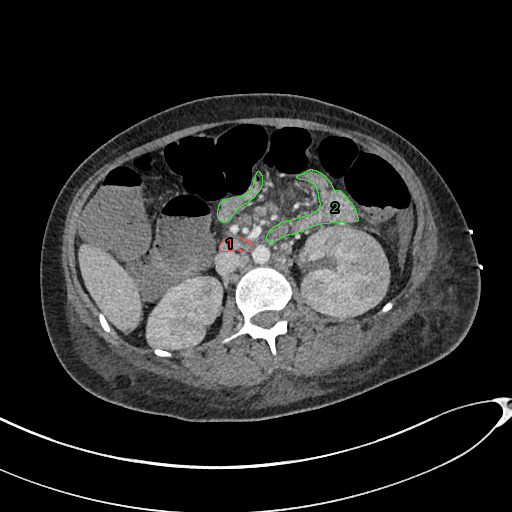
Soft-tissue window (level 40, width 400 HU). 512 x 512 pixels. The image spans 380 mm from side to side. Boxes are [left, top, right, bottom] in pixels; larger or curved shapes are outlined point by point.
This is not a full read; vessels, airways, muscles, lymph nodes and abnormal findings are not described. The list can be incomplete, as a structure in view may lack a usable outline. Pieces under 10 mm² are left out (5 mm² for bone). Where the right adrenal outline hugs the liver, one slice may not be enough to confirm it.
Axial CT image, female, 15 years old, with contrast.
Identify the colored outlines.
1: duodenum
2: small intestine
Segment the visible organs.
| Label | Position |
|---|---|
| Spinal canal | outline 263,310 272,311 275,314 276,318 275,323 267,328 258,326 254,322 255,315 |
| Liver | outline 82,243 99,248 111,255 135,284 141,298 142,312 136,326 128,333 123,333 115,326 90,295 82,278 78,261 78,249 |
| Duodenum | outline 227,237 239,237 248,240 253,244 253,249 251,251 242,251 236,249 220,251 219,245 223,239 |
| Small intestine | outline 257,171 259,171 262,175 262,185 259,191 253,198 239,207 229,220 225,222 220,221 217,217 217,209 219,203 224,199 242,196 246,194 253,184 254,177; outline 309,169 322,173 335,190 340,190 346,196 354,206 358,220 322,223 269,242 266,239 266,235 272,227 280,222 310,214 319,207 320,203 315,185 310,181 296,177 |
| Large intestine | outline 240,122 300,126 347,136 379,154 397,169 410,190 411,206 404,212 393,213 384,221 372,223 360,215 355,203 315,162 297,174 279,173 258,164 246,192 224,197 210,205 209,230 215,241 211,264 205,270 176,282 156,300 144,302 127,268 107,250 78,236 76,228 82,209 113,167 154,152 181,136 194,133 214,135 |
| Right kidney | outline 196,276 209,276 220,282 222,287 220,312 213,322 205,327 204,336 193,347 173,350 151,347 145,338 145,325 149,314 171,288 |
| Left kidney | outline 332,226 349,226 370,235 381,246 387,259 389,282 383,297 366,311 351,317 316,311 305,302 300,290 301,280 308,271 327,269 336,272 339,269 338,263 328,256 309,263 300,257 303,244 312,233 |
| Bones | [100, 314, 109, 331]; [155, 349, 170, 356]; outline 257,268 269,268 276,271 286,280 291,289 289,299 281,309 263,309 249,319 251,324 265,329 273,327 279,321 286,322 286,331 278,334 274,339 276,350 274,354 264,338 253,338 247,332 224,341 236,334 244,325 244,316 236,302 236,290 242,278; [383, 304, 391, 311] |
| Skin surface | outline 229,94 291,94 351,110 397,133 430,162 463,215 479,262 477,309 467,333 453,350 421,369 354,397 319,409 261,421 187,421 136,411 94,395 71,377 50,341 40,291 44,233 60,191 84,160 129,127 186,102 |